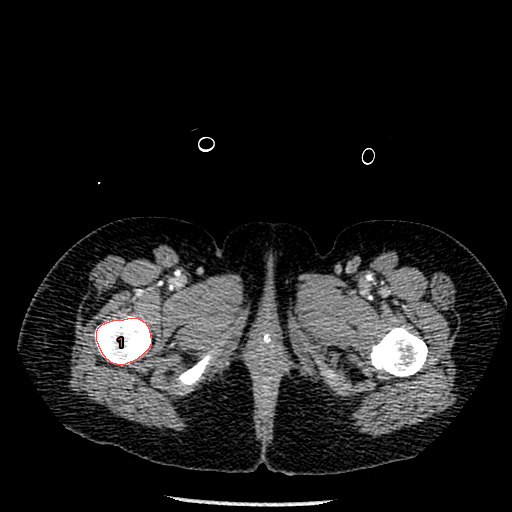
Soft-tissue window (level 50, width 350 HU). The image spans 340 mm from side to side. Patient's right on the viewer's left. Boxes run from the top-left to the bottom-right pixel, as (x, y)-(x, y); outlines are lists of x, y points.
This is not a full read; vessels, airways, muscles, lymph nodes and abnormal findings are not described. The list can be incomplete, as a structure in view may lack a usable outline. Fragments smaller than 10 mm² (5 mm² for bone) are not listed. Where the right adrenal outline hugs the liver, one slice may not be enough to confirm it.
Pediatric CT, axial slice, 10-year-old girl, contrast-enhanced.
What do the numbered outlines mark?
1: right proximal femur
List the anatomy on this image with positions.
The right proximal femur is at outline (127, 318) (138, 318) (146, 323) (150, 332) (151, 344) (141, 356) (133, 361) (125, 364) (112, 363) (105, 358) (98, 346) (96, 341) (96, 330) (101, 324) (106, 322). Other bones at outline (206, 357) (208, 357) (206, 359) (207, 363) (198, 378) (191, 383) (184, 383) (180, 378) (181, 375); outline (397, 327) (403, 328) (420, 339) (427, 348) (427, 354) (422, 366) (410, 375) (395, 375) (383, 368) (379, 369) (375, 367) (371, 361) (373, 346) (377, 345) (388, 333). Outer skin contour at outline (135, 216) (185, 220) (217, 238) (249, 222) (287, 223) (302, 229) (322, 249) (330, 246) (344, 229) (359, 222) (405, 220) (426, 224) (463, 244) (492, 276) (505, 299) (501, 326) (483, 372) (467, 399) (445, 427) (407, 459) (352, 473) (307, 477) (264, 469) (245, 474) (192, 471) (151, 463) (115, 447) (89, 441) (70, 430) (42, 396) (18, 346) (20, 328) (30, 301) (56, 261) (95, 229).